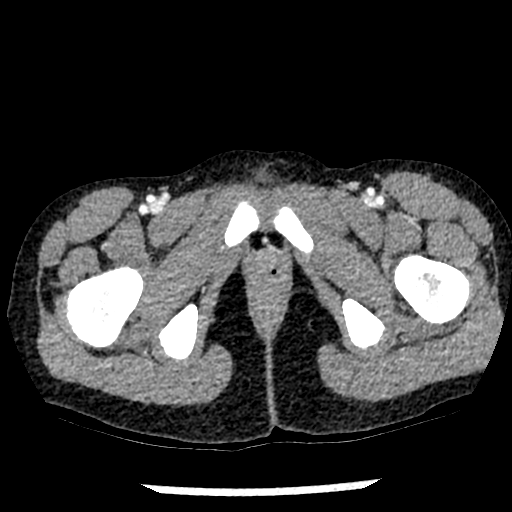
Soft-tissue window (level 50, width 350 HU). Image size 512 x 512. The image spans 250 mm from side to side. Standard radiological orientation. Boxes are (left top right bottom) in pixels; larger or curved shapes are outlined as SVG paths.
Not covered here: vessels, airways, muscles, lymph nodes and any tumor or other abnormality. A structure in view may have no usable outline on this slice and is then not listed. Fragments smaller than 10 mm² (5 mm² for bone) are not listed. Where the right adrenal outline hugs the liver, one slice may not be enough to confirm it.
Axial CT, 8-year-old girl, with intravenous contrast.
On this slice:
- Right proximal femur: outline M121 267L132 268L141 275L143 291L139 302L113 343L104 347L89 345L78 339L68 326L65 314L68 294L81 281Z; 10.7 cm²
- Left proximal femur: outline M411 255L423 256L448 264L463 273L468 282V296L463 309L455 317L443 323L430 322L420 316L397 289L394 283L396 267L401 260Z; 8.9 cm²
- Other bones: (159 304 198 359); outline M241 202H246L255 210L259 222L257 227L241 241L229 246L224 240V235L236 208Z; outline M283 207H287L293 212L303 228L309 234L313 242V247L310 251L305 252L301 250L276 229L274 219L279 213V210Z; (342 298 384 348)
- Skin surface: outline M234 150L293 151L333 166H351L382 159L433 162L463 173L487 193L510 222V301L489 359L467 393L413 419L370 431L331 436L275 433L248 442L220 445L171 441L116 429L63 409L42 394L22 358L8 314L16 259L36 217L54 199L83 184L123 176L172 174Z